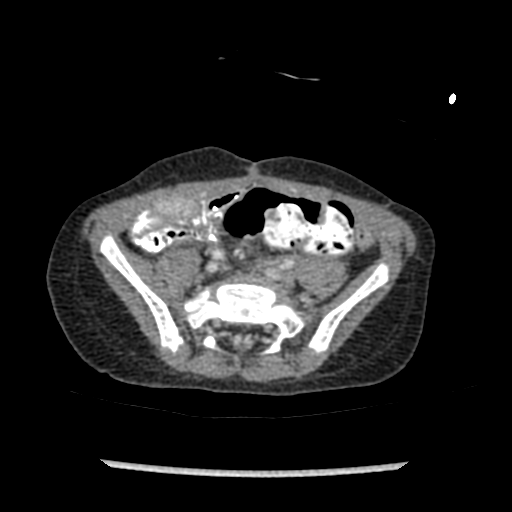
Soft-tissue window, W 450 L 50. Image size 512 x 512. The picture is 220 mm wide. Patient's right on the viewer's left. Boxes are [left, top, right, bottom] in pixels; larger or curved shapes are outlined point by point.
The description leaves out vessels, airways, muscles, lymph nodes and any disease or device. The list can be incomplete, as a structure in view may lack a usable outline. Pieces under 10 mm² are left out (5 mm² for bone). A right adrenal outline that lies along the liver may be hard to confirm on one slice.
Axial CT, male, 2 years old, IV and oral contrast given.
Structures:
[{"structure": "small intestine", "location": ["outline 247,185 249,187 232,198 220,213 219,242 183,239 172,243 162,251 149,252 135,246 128,238 133,221 140,211 149,205", "[358, 222, 375, 249]"]},
{"structure": "large intestine", "location": ["outline 257,184 304,196 335,198 350,204 355,216 355,240 351,251 333,256 284,251 256,238 233,246 229,244 220,230 222,215 228,205"]},
{"structure": "bones", "location": ["outline 107,236 111,236 126,261 142,282 166,305 177,328 178,335 182,339 182,343 178,345 175,351 172,351 167,346 161,344 159,329 149,305 137,289 101,251 100,246 104,238", "outline 225,284 249,284 270,289 275,294 272,305 289,307 303,323 302,327 292,336 284,337 277,351 269,353 265,352 280,334 278,325 273,322 237,322 210,317 198,327 193,327 188,320 191,313 185,309 184,305 206,290 209,291 207,299 218,303 216,292 220,286", "[204, 336, 215, 348]", "outline 380,264 383,264 387,267 387,280 360,299 344,314 334,329 327,347 324,350 318,352 310,347 309,344 325,316 349,298 367,280"]},
{"structure": "skin surface", "location": ["outline 197,148 218,148 255,159 299,157 328,164 366,182 426,222 434,240 434,259 425,318 412,356 397,373 361,387 269,396 133,385 97,371 79,356 57,320 47,286 50,253 62,225 89,198 163,158"]}]